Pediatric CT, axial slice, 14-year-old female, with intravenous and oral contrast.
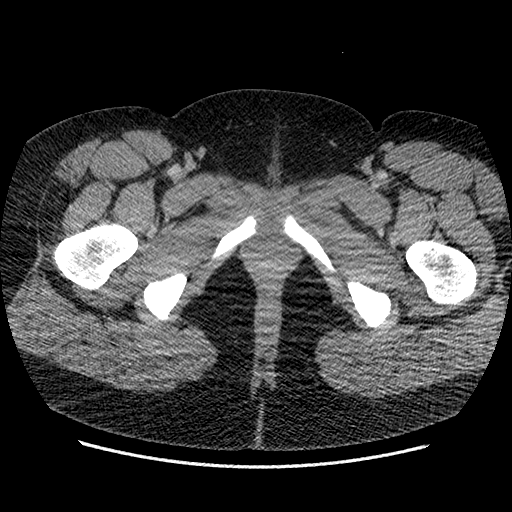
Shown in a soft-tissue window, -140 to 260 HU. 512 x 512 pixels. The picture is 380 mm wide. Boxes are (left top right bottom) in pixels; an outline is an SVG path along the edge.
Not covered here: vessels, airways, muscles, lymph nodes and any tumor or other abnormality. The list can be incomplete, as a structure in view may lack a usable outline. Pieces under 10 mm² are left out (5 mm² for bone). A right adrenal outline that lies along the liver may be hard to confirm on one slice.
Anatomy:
Right proximal femur: outline M106 225H119L129 231L135 237L137 247L122 264L110 272L99 287L86 289L68 279L60 271L54 261L53 251L65 238L92 227Z; 20.3 cm². Left proximal femur at outline M422 241L449 246L470 259L475 269L476 279L471 291L464 299L455 303H439L428 296L423 282L406 261L407 248Z; 17.5 cm². The other bones are at (143 272 186 319); outline M249 216H252L255 220L254 233L229 249L226 252V255L220 254L218 256H215L214 255L220 240L229 231L239 226Z; outline M288 216H291L300 227L316 239L330 261L332 267L331 270L328 269L316 257L309 253L299 242L295 241L284 231L285 220Z; (348 281 390 327). The skin surface is at outline M248 88L329 98L355 109L374 124L401 111L434 112L471 124L481 136L497 173L510 217V294L491 355L466 400L448 419L403 437L344 449L307 453L207 451L149 443L99 431L55 411L36 386L12 333L1 293L0 272L1 218L14 173L28 142L53 124L93 110L137 106L171 114L207 96Z.